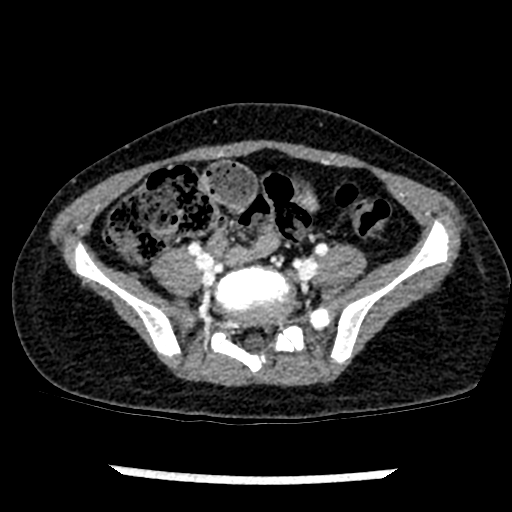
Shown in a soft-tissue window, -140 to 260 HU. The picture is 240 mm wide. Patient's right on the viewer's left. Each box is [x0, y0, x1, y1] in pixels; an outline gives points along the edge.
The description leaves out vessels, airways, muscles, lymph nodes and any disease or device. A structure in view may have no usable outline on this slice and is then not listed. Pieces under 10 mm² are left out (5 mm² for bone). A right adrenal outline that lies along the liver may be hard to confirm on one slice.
CT, axial slice, 7-year-old girl, IV contrast given.
Anatomy:
Small intestine: outline 217,160 235,160 256,175 271,169 306,178 313,186 320,205 306,236 297,244 281,239 269,256 225,267 224,262 206,247 209,236 219,231 232,242 248,244 254,239 255,231 238,225 203,185 203,171; 17.8 cm². The large intestine is at outline 176,163 188,164 195,171 214,203 215,215 226,216 226,226 218,230 213,224 202,236 182,237 145,265 134,265 104,243 102,229 106,215 151,171; outline 344,180 355,181 359,185 361,194 364,197 378,195 389,201 391,205 391,215 381,231 373,233 366,239 359,237 355,233 351,218 339,210 332,200 334,188; 21.5 cm². Bones: outline 78,244 83,246 96,267 110,281 129,294 157,308 165,315 179,347 178,353 168,356 158,351 142,318 130,304 107,286 76,271 75,250; outline 218,332 223,333 228,341 247,353 251,355 256,355 258,357 263,356 265,361 261,363 260,368 254,372 243,362 226,354 215,352 211,346 211,339 212,336; outline 251,267 259,267 275,272 283,279 283,284 287,288 287,292 282,296 283,300 280,301 276,298 272,302 267,301 257,305 252,303 248,308 243,310 229,310 216,298 220,290 219,286 221,281 238,270; outline 290,326 296,326 301,330 303,347 300,350 294,348 292,351 277,350 275,346 278,335; [310, 308, 329, 328]; outline 436,221 443,226 448,236 446,260 416,271 378,298 361,321 349,357 342,362 335,360 331,354 336,340 338,323 344,309 349,304 385,287 401,274 419,253. Skin surface: outline 241,102 301,104 341,114 429,161 464,190 510,265 510,301 487,362 470,388 440,401 389,411 309,420 229,419 131,409 85,399 58,388 38,371 26,354 16,330 12,281 20,252 51,199 82,170 136,138 199,110.